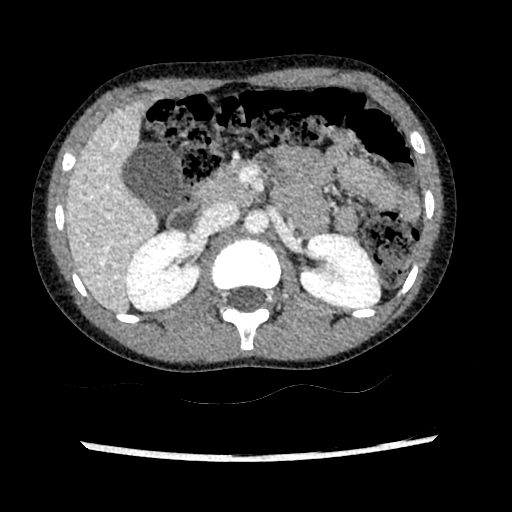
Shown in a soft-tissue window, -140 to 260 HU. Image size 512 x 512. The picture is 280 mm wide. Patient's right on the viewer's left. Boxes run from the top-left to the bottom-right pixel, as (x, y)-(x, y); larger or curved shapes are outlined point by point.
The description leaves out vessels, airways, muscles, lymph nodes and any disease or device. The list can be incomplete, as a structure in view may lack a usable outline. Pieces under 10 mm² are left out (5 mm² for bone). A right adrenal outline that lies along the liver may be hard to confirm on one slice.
CT, axial slice, 9 y, boy, contrast-enhanced.
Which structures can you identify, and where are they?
- Spinal canal: (229, 285)-(263, 312)
- Liver: outline (145, 98) (150, 100) (143, 111) (136, 143) (121, 160) (118, 175) (124, 189) (154, 215) (157, 224) (155, 230) (136, 246) (125, 266) (124, 290) (129, 306) (123, 313) (114, 313) (91, 295) (78, 271) (67, 235) (66, 195) (79, 153) (97, 126) (114, 109)
- Gallbladder: outline (144, 143) (160, 144) (166, 147) (174, 155) (179, 165) (179, 200) (165, 215) (154, 213) (126, 188) (121, 178) (121, 167) (124, 160) (137, 146)
- Pancreas: outline (231, 163) (235, 163) (240, 166) (237, 177) (248, 187) (251, 192) (252, 202) (247, 206) (240, 205) (235, 201) (227, 198) (206, 200) (200, 195) (200, 190) (202, 187) (221, 168)
- Duodenum: outline (194, 196) (205, 201) (207, 205) (202, 211) (191, 231) (188, 233) (180, 229) (167, 228) (165, 225) (166, 218) (179, 205) (189, 202)
- Small intestine: outline (372, 105) (391, 116) (411, 151) (418, 177) (419, 218) (414, 221) (395, 209) (370, 205) (335, 183) (329, 183) (322, 187) (323, 199) (331, 208) (350, 205) (355, 209) (358, 216) (356, 234) (352, 237) (336, 231) (323, 231) (304, 238) (270, 199) (270, 184) (254, 163) (254, 154) (277, 145) (318, 148) (323, 153) (332, 143) (328, 133) (333, 128) (347, 128) (356, 112)
- Large intestine: outline (326, 85) (365, 92) (369, 96) (367, 105) (352, 115) (346, 127) (333, 126) (321, 144) (264, 144) (250, 133) (228, 131) (222, 140) (224, 163) (187, 201) (180, 202) (180, 160) (167, 144) (151, 138) (144, 127) (144, 114) (152, 100) (164, 95) (198, 91) (221, 93) (248, 87); outline (382, 209) (392, 210) (403, 215) (417, 228) (420, 234) (417, 250) (403, 281) (397, 288) (391, 290) (382, 287) (374, 263) (360, 238) (360, 224) (364, 217) (375, 210)
- Right kidney: outline (165, 231) (180, 231) (185, 234) (191, 254) (199, 268) (199, 275) (191, 290) (176, 303) (156, 311) (143, 311) (135, 307) (128, 297) (126, 271) (140, 245)
- Left kidney: outline (323, 233) (348, 236) (364, 250) (373, 266) (380, 289) (376, 303) (361, 308) (339, 307) (317, 298) (303, 287) (300, 275) (305, 269) (325, 267) (326, 264) (321, 258) (308, 252) (308, 241) (313, 236)
- Bones: (55, 205)-(64, 229); (62, 153)-(75, 170); (72, 274)-(86, 295); (117, 313)-(138, 323); outline (247, 239) (256, 240) (273, 250) (280, 266) (280, 275) (276, 284) (270, 288) (254, 285) (240, 285) (226, 289) (219, 288) (212, 278) (212, 267) (216, 257) (224, 248) (235, 241); outline (228, 308) (234, 309) (240, 313) (250, 313) (260, 308) (264, 308) (269, 312) (267, 319) (261, 322) (255, 329) (252, 341) (253, 347) (251, 349) (242, 349) (241, 338) (237, 327) (232, 322) (226, 321) (223, 318) (221, 311) (225, 311); (353, 307)-(374, 317); (401, 266)-(417, 293); (410, 132)-(425, 153); (425, 191)-(434, 218)
- Skin surface: outline (290, 54) (341, 56) (373, 66) (398, 84) (435, 128) (451, 166) (456, 218) (449, 260) (432, 296) (404, 327) (386, 340) (346, 361) (317, 369) (236, 367) (197, 372) (167, 371) (130, 361) (97, 344) (53, 301) (34, 256) (30, 223) (32, 197) (38, 172) (55, 137) (98, 87) (128, 70) (164, 62) (245, 60)